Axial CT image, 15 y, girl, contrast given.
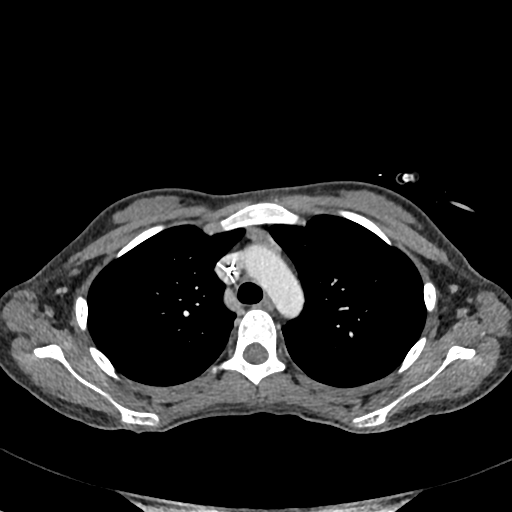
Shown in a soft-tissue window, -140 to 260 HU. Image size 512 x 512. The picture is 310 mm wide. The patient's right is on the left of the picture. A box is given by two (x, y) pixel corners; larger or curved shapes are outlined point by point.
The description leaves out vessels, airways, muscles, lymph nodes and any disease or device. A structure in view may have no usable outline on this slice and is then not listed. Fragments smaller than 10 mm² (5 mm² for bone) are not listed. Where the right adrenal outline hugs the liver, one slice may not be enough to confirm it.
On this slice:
- Spinal canal: (244, 344)-(267, 363)
- Right lung: outline (176, 226) (194, 226) (206, 236) (242, 230) (242, 235) (213, 266) (213, 273) (224, 286) (221, 302) (234, 314) (233, 324) (221, 352) (198, 375) (172, 385) (151, 385) (127, 377) (95, 343) (88, 326) (88, 293) (96, 277) (111, 262) (149, 238)
- Left lung: outline (322, 214) (350, 220) (402, 252) (415, 267) (423, 285) (425, 321) (401, 362) (386, 375) (351, 387) (330, 385) (311, 377) (290, 355) (282, 332) (283, 326) (302, 313) (306, 297) (294, 262) (278, 242) (278, 228) (282, 224) (304, 228) (315, 216)
- Thymus: outline (248, 227) (255, 227) (264, 230) (278, 246) (281, 251) (281, 255) (276, 254) (251, 238) (247, 234)
- Esophagus: (259, 296)-(273, 312)
- Right breast: outline (159, 195) (179, 196) (181, 198) (181, 203) (173, 209) (153, 215) (117, 224) (110, 222) (112, 216) (117, 211) (141, 199)
- Left breast: outline (340, 189) (364, 189) (383, 194) (411, 213) (421, 222) (424, 229) (417, 229) (379, 209) (364, 203) (341, 198) (337, 195) (337, 192)
- Bones: outline (52, 344) (55, 344) (60, 348) (65, 360) (72, 370) (82, 379) (100, 389) (114, 402) (124, 408) (135, 412) (155, 414) (157, 416) (155, 424) (143, 425) (141, 423) (131, 423) (123, 421) (121, 412) (105, 395) (81, 382) (59, 360) (51, 357) (40, 358) (35, 355) (34, 350) (36, 348); (75, 297)-(87, 329); outline (90, 348) (96, 349) (109, 361) (116, 377) (106, 373) (96, 363) (92, 357); outline (157, 226) (160, 226) (161, 229) (124, 253) (118, 255) (118, 253) (135, 237) (142, 232); outline (260, 203) (271, 203) (281, 206) (295, 215) (297, 218) (293, 223) (264, 222) (255, 224) (241, 224) (227, 228) (223, 227) (221, 223) (223, 220) (247, 206); outline (251, 310) (264, 311) (271, 318) (275, 328) (276, 358) (284, 365) (282, 370) (268, 374) (256, 384) (241, 372) (234, 369) (226, 369) (221, 366) (233, 357) (236, 350) (240, 322) with a hole (255, 341) (260, 343) (268, 352) (268, 358) (261, 364) (250, 364) (242, 356) (245, 347); outline (342, 212) (350, 212) (357, 214) (369, 220) (386, 236) (389, 240) (389, 243) (367, 227) (344, 216) (341, 213); outline (456, 345) (474, 350) (475, 353) (473, 357) (470, 359) (457, 358) (452, 360) (429, 382) (399, 400) (387, 412) (384, 420) (381, 423) (370, 425) (367, 427) (358, 427) (355, 424) (355, 418) (364, 416) (366, 414) (389, 405) (412, 388) (432, 376) (442, 365) (450, 348); outline (422, 338) (425, 339) (425, 343) (419, 355) (407, 368) (400, 371) (399, 370) (407, 354) (411, 348); (424, 283)-(435, 310)
- Skin surface: outline (333, 180) (369, 182) (399, 191) (429, 217) (476, 270) (510, 293) (510, 375) (465, 407) (389, 431) (357, 433) (297, 417) (262, 413) (207, 417) (164, 431) (144, 433) (105, 430) (72, 419) (42, 402) (1, 371) (1, 294) (34, 275) (114, 202) (156, 188) (232, 194)